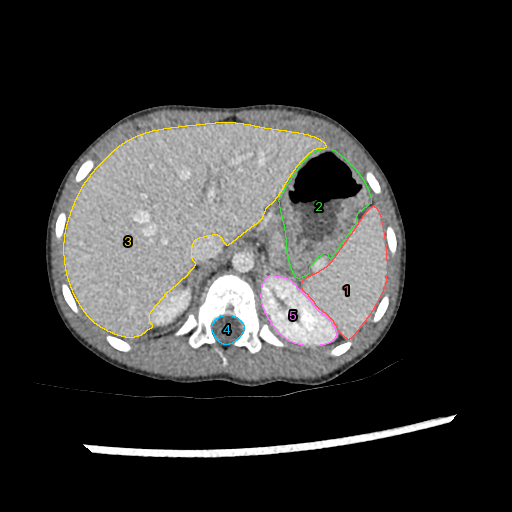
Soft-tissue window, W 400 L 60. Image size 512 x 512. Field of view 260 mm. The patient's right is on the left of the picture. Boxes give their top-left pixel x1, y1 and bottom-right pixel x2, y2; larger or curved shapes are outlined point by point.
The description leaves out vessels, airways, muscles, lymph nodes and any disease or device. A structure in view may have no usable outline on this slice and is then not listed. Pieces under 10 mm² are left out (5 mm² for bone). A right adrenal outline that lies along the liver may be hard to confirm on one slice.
Axial CT, girl, 5 years old, contrast-enhanced.
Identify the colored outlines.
1: spleen
2: stomach
3: liver
4: spinal canal
5: left kidney
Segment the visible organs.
- Spinal canal: x1=211 y1=315 x2=244 y2=344
- Liver: outline [215, 122, 243, 123, 308, 134, 323, 141, 326, 147, 314, 149, 299, 163, 278, 196, 265, 209, 262, 218, 231, 243, 226, 245, 216, 234, 193, 242, 191, 257, 195, 265, 150, 312, 151, 328, 134, 337, 107, 331, 83, 311, 65, 270, 64, 233, 82, 185, 114, 149, 137, 135, 163, 128]
- Spleen: outline [372, 206, 379, 211, 383, 225, 386, 282, 369, 316, 347, 339, 302, 290, 301, 282, 332, 260]
- Stomach: outline [320, 149, 335, 150, 357, 170, 369, 190, 371, 203, 357, 214, 357, 222, 332, 257, 330, 259, 323, 253, 310, 266, 307, 275, 297, 278, 288, 261, 278, 199, 301, 163]
- Pancreas: outline [278, 214, 281, 219, 284, 235, 285, 256, 289, 267, 289, 270, 286, 273, 279, 270, 274, 264, 268, 252, 266, 241, 268, 227, 275, 216]
- Right adrenal gland: x1=187 y1=271 x2=197 y2=290
- Right kidney: outline [181, 285, 185, 285, 190, 293, 190, 300, 185, 309, 177, 317, 164, 325, 156, 325, 153, 323, 150, 319, 150, 316, 154, 309, 170, 291]
- Left kidney: outline [269, 275, 291, 280, 331, 321, 336, 331, 335, 338, 325, 344, 303, 345, 283, 337, 268, 319, 261, 303, 262, 283]
- Bones: x1=55 y1=213 x2=65 y2=237; x1=62 y1=284 x2=77 y2=311; x1=76 y1=160 x2=92 y2=181; x1=107 y1=336 x2=130 y2=351; outline [224, 277, 237, 278, 248, 285, 251, 290, 259, 324, 256, 336, 261, 345, 255, 352, 251, 352, 245, 345, 235, 345, 245, 328, 243, 322, 233, 312, 220, 314, 212, 320, 210, 324, 214, 338, 212, 343, 204, 342, 197, 347, 190, 344, 191, 336, 198, 329, 196, 324, 185, 333, 177, 334, 190, 315, 194, 317, 196, 322, 198, 321, 200, 307, 205, 301, 210, 286, 218, 278]; x1=260 y1=325 x2=282 y2=346; x1=331 y1=342 x2=350 y2=355; x1=366 y1=173 x2=380 y2=192; x1=374 y1=296 x2=388 y2=321; x1=386 y1=227 x2=396 y2=252
- Skin surface: outline [263, 104, 306, 108, 331, 118, 359, 141, 385, 176, 400, 213, 405, 239, 401, 298, 385, 335, 359, 362, 319, 385, 276, 383, 249, 387, 218, 381, 172, 382, 139, 375, 102, 359, 84, 346, 64, 323, 48, 279, 48, 220, 66, 173, 102, 133, 140, 110, 168, 105, 229, 108]